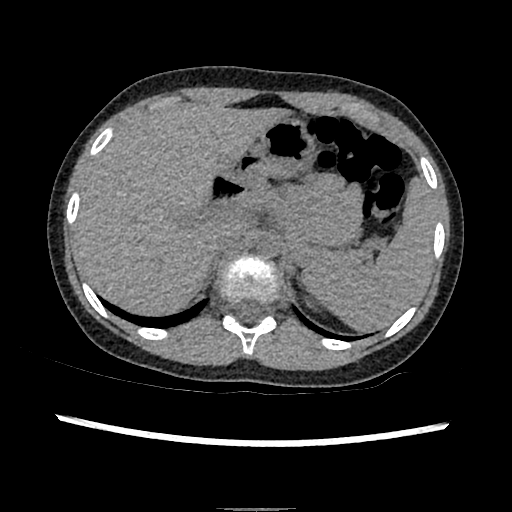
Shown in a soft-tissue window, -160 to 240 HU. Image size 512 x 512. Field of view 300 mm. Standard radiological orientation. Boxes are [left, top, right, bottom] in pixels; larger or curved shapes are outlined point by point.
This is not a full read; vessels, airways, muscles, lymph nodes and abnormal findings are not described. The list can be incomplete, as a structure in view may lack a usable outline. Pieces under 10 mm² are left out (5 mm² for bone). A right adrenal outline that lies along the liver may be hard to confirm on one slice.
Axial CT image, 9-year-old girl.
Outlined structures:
Liver: outline 176,103 236,109 284,109 292,113 230,154 209,180 207,202 210,205 225,204 243,214 247,220 245,229 209,258 196,292 185,305 164,315 146,315 113,303 91,285 78,257 77,218 88,178 114,137 140,116; 93.2 cm²
Right lung: outline 202,302 203,306 192,317 175,325 170,325 167,327 148,327 146,325 139,325 133,321 129,321 117,315 108,307 108,305 111,305 132,316 140,316 142,318 163,318 166,316 173,316 175,314 185,312 198,303; 2.9 cm²
Right adrenal gland: [200, 255, 218, 291]
Duodenum: [208, 173, 246, 203]; 2.7 cm²
Stomach: outline 283,119 294,119 302,123 315,147 315,155 305,168 286,177 267,177 255,185 240,183 225,174 222,167 234,153 258,142 270,127; 13.2 cm²
Pancreas: outline 265,182 271,184 277,192 282,210 280,217 276,216 267,206 261,203 251,203 242,209 236,209 230,205 232,202 243,196 251,189; outline 288,226 302,240 311,246 324,250 349,250 358,248 367,239 373,236 380,236 381,244 375,250 372,257 353,265 311,264 300,260 294,253 287,236; 8.8 cm²
Spinal canal: [236, 296, 265, 322]
Small intestine: outline 314,172 338,174 347,185 356,184 361,188 360,226 363,233 355,241 341,246 312,243 285,220 278,186 286,181 296,183 302,176; 17.0 cm²
Left adrenal gland: outline 288,261 290,261 294,266 303,286 301,287 293,276 290,279 290,284 297,299 292,295 286,282 285,273 286,263; 1.0 cm²
Spleen: outline 415,177 426,188 433,209 433,241 425,276 412,300 395,318 377,329 360,331 313,296 303,281 301,271 309,266 354,268 373,264 402,223 408,188; 30.4 cm²
Left kidney: [304, 294, 322, 313]
Large intestine: outline 323,114 347,118 366,134 376,132 402,149 403,160 397,169 406,188 397,213 388,224 381,224 375,216 365,218 361,213 364,191 376,188 381,172 379,170 375,170 363,183 348,183 335,168 325,169 317,163 318,151 333,146 317,141 309,133 307,123; 20.1 cm²
Bones: [67, 193, 79, 222]; outline 84,284 88,286 95,294 103,307 106,316 103,316 98,312 89,302 84,293; [91, 128, 111, 154]; [138, 328, 166, 339]; outline 226,316 233,318 239,325 248,329 257,327 267,317 271,317 274,320 275,326 273,329 260,334 254,342 251,353 246,353 243,350 241,338 237,334 224,327 223,321; [230, 258, 272, 280]; [322, 339, 350, 350]; outline 411,308 414,308 414,311 407,323 396,332 387,336 386,333 395,321; [421, 158, 436, 187]; [434, 223, 444, 256]
Skin surface: outline 199,66 311,72 368,84 404,104 438,147 453,175 461,201 461,264 453,291 434,328 421,345 393,370 363,383 323,388 189,381 129,363 108,353 85,334 70,313 54,276 47,237 50,197 66,154 84,128 133,83 161,72